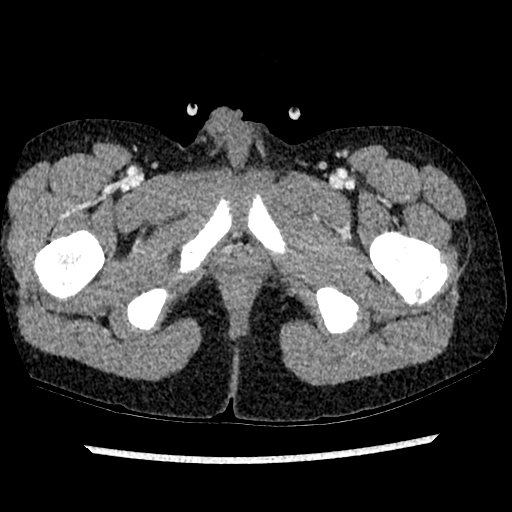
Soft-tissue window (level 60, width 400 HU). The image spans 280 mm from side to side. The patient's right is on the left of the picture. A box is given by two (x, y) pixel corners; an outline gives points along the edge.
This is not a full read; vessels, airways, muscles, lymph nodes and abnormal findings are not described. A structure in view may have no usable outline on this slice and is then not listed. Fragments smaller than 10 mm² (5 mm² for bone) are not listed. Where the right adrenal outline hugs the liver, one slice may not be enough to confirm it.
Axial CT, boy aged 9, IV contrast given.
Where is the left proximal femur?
Outline (387, 232) (430, 244) (440, 252) (441, 261) (447, 266) (447, 276) (443, 284) (422, 303) (412, 304) (405, 301) (370, 259) (371, 243).
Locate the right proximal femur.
Outline (83, 230) (89, 232) (99, 243) (105, 255) (105, 261) (91, 280) (77, 292) (67, 297) (54, 296) (48, 292) (38, 277) (34, 263) (36, 255) (54, 240).
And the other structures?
- Other bones: outline (153, 289) (163, 289) (165, 290) (167, 295) (153, 326) (149, 329) (141, 329) (134, 326) (128, 319) (127, 307) (130, 302) (136, 297); outline (222, 199) (228, 202) (228, 212) (231, 216) (231, 225) (229, 229) (209, 250) (196, 268) (187, 272) (180, 271) (183, 246) (193, 239) (209, 221) (217, 205); outline (256, 195) (260, 197) (267, 213) (280, 231) (282, 240) (285, 244) (283, 253) (274, 252) (267, 248) (248, 227) (248, 216); outline (323, 287) (332, 287) (336, 289) (353, 300) (358, 306) (358, 310) (356, 312) (357, 319) (351, 327) (344, 332) (332, 333) (324, 323) (315, 295) (317, 291)
- Outer skin contour: outline (224, 108) (235, 110) (293, 142) (339, 128) (393, 125) (427, 134) (452, 151) (468, 168) (485, 197) (497, 232) (507, 284) (507, 304) (489, 354) (467, 371) (396, 403) (342, 417) (289, 423) (250, 421) (228, 414) (204, 419) (148, 415) (93, 401) (35, 378) (20, 354) (1, 299) (1, 213) (26, 146) (37, 135) (54, 126) (94, 118) (136, 122) (151, 126) (175, 140) (186, 141) (195, 135) (211, 113)